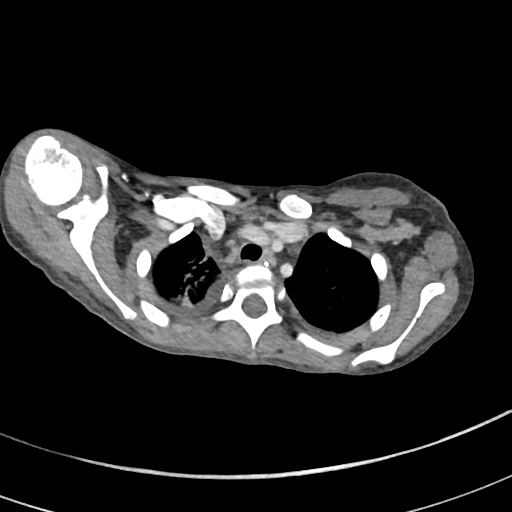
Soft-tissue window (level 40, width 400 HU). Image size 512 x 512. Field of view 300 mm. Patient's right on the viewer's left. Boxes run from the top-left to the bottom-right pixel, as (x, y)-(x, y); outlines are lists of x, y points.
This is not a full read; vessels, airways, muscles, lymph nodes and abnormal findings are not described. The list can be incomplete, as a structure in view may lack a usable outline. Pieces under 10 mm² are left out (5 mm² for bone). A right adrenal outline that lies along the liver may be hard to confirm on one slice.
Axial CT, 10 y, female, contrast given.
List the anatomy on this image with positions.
Spinal canal: (242, 294)-(266, 317)
Right lung: outline (191, 234) (194, 234) (199, 239) (203, 254) (199, 259) (197, 260) (194, 257) (187, 262) (189, 268) (183, 274) (181, 284) (176, 291) (168, 291) (164, 293) (156, 285) (154, 278) (154, 266) (158, 257) (167, 248)
Left lung: outline (317, 234) (324, 234) (336, 244) (361, 255) (375, 275) (375, 308) (365, 320) (350, 329) (338, 331) (309, 321) (286, 290) (286, 281) (294, 273) (304, 245)
Esophagus: outline (265, 249) (270, 250) (276, 260) (276, 264) (273, 268) (269, 269) (259, 263) (247, 265) (249, 261) (253, 262) (259, 260)
Bones: outline (42, 136) (50, 136) (56, 140) (61, 149) (77, 158) (81, 167) (81, 183) (78, 190) (68, 200) (56, 205) (48, 204) (38, 197) (26, 173) (26, 157) (35, 141); outline (85, 195) (93, 204) (105, 195) (107, 210) (96, 224) (92, 233) (89, 245) (91, 256) (95, 268) (104, 284) (123, 304) (135, 313) (134, 317) (124, 316) (117, 304) (103, 289) (72, 245) (69, 235) (74, 227) (74, 223) (70, 219) (58, 216) (60, 212) (80, 202); (97, 166)-(107, 187); (136, 250)-(151, 276); outline (143, 301) (151, 304) (161, 311) (168, 319) (167, 324) (161, 326) (150, 321) (143, 312) (141, 307) (141, 303); (169, 222)-(193, 242); (188, 185)-(235, 204); outline (266, 286) (270, 286) (273, 291) (274, 308) (281, 320) (277, 323) (271, 323) (265, 327) (258, 336) (255, 343) (252, 345) (249, 334) (239, 322) (234, 319) (217, 319) (214, 316) (232, 304) (237, 292) (241, 288) (249, 289) with a hole (250, 293) (259, 294) (264, 299) (268, 308) (267, 311) (258, 318) (250, 318) (243, 312) (241, 308) (242, 300); (221, 285)-(231, 300); (237, 266)-(270, 284); (278, 290)-(284, 298); (280, 195)-(311, 218); outline (301, 334) (306, 334) (323, 344) (337, 348) (340, 350) (340, 352) (333, 355) (326, 355) (313, 348) (308, 347) (298, 338); (328, 228)-(351, 246); outline (430, 283) (440, 283) (444, 286) (444, 290) (440, 294) (437, 294) (431, 298) (424, 306) (421, 313) (415, 319) (409, 331) (396, 348) (393, 358) (386, 363) (382, 363) (373, 359) (368, 359) (354, 365) (352, 362) (359, 355) (374, 348) (383, 347) (391, 344) (406, 330) (416, 316) (420, 303) (421, 291); outline (386, 305) (390, 307) (386, 320) (379, 328) (373, 330) (370, 323) (372, 317) (379, 309); (371, 254)-(386, 279)
Skin surface: outline (47, 128) (70, 132) (139, 168) (166, 175) (253, 185) (322, 184) (364, 172) (383, 172) (406, 178) (443, 205) (464, 239) (473, 265) (469, 302) (458, 321) (425, 352) (401, 367) (382, 373) (311, 373) (271, 365) (179, 355) (148, 347) (84, 307) (1, 236) (1, 162) (26, 135)